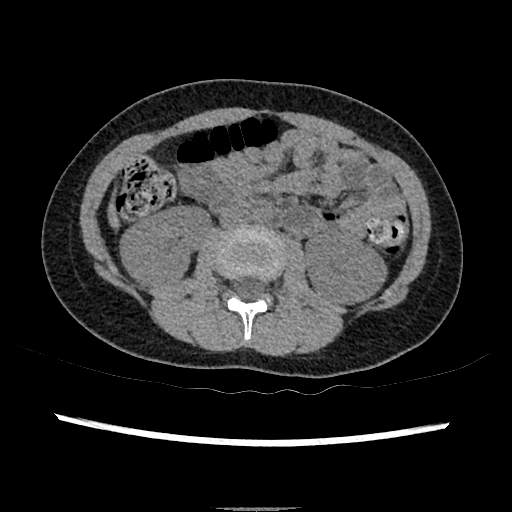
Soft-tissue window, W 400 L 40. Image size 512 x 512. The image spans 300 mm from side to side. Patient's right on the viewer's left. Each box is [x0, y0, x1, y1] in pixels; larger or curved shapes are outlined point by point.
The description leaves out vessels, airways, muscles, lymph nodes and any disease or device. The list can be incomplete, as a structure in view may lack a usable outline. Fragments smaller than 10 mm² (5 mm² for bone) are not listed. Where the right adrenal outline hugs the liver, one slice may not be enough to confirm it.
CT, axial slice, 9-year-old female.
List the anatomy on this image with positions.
The spinal canal is at [236, 277, 263, 298]. The liver is at [108, 200, 119, 228]. The duodenum is at outline 230,196 243,196 252,199 264,200 270,205 237,205 230,207 219,213 213,213 210,210 208,205 211,202 219,198. Small intestine: outline 289,129 306,130 331,138 338,146 358,150 370,162 385,167 403,195 406,207 392,217 369,216 362,238 336,230 296,237 281,223 285,210 300,205 335,210 352,192 344,189 337,198 290,192 254,196 229,194 202,202 180,190 174,158 181,141 202,144 225,157 276,142. The large intestine is at outline 140,155 149,157 173,175 177,181 177,192 172,199 155,210 139,219 130,221 122,218 117,213 115,199 121,189 121,169 130,160; [191, 116, 278, 154]; [366, 210, 409, 256]. Right kidney: outline 179,206 196,206 209,214 211,225 205,238 190,254 185,272 175,281 161,286 137,281 122,262 119,243 123,233 144,218. Left kidney: outline 323,233 351,236 379,255 385,264 386,276 374,294 356,303 339,303 322,297 315,290 307,269 305,244 310,238. Bones at outline 233,297 246,304 254,303 260,300 263,300 266,304 266,309 264,311 258,311 254,314 251,322 251,330 248,339 244,337 245,326 241,314 238,311 231,310 227,306 228,301. The skin surface is at outline 221,78 307,84 345,94 394,119 427,153 457,214 463,262 459,288 449,312 431,336 415,350 371,369 320,379 286,377 250,369 177,367 142,359 109,345 82,326 60,302 46,275 41,242 46,208 65,169 105,124 133,103 174,86.